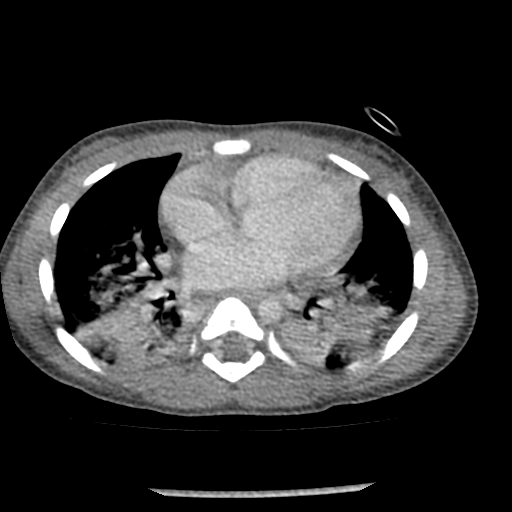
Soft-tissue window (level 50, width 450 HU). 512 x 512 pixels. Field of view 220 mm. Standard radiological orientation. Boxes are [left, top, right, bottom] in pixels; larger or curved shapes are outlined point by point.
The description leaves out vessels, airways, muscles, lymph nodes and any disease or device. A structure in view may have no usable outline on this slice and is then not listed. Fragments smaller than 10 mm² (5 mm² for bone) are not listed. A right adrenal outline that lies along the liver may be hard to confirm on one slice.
Axial CT, female aged 3, with intravenous and oral contrast.
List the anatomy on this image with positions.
| Label | Position |
|---|---|
| Right lung | outline 173,154 179,158 157,201 161,243 149,248 142,239 142,233 135,230 130,238 135,248 133,256 123,254 118,261 102,265 89,277 89,317 79,319 70,328 58,298 55,280 58,239 70,211 88,190 112,172 138,160; [118, 261, 134, 272] |
| Heart | outline 264,152 309,160 355,185 360,230 354,246 345,260 325,275 241,291 210,292 189,286 181,272 184,245 170,231 160,211 160,197 165,185 175,173 189,166 |
| Spinal canal | [216, 332, 248, 359] |
| Left lung | outline 363,185 368,186 386,202 401,223 409,244 412,263 411,289 401,311 373,290 377,285 376,281 360,279 342,270 362,240 360,190 |
| Bones | [39, 259, 53, 301]; [50, 203, 69, 235]; outline 58,328 61,328 72,336 87,351 90,358 100,369 99,371 93,370 85,366 69,353 58,338; [84, 163, 115, 185]; [190, 340, 195, 352]; outline 228,297 237,298 248,308 255,322 263,332 263,336 260,340 245,336 234,329 228,330 211,339 204,339 201,336 201,333 207,325 207,321 216,306; outline 257,351 264,356 262,363 235,381 230,381 222,377 202,361 206,353 211,353 221,363 239,362 244,364; [214, 140, 249, 154]; outline 270,332 273,334 273,337 280,349 289,358 292,364 278,357 271,351 268,342; [329, 154, 368, 178]; outline 413,313 417,315 417,321 413,331 395,353 381,361 380,360 382,358 386,344 405,319; [387, 194, 409, 224]; [414, 250, 427, 288] |
| Skin surface | outline 159,119 220,124 314,121 354,128 388,143 429,185 471,267 477,289 477,312 471,333 461,350 432,377 399,393 295,416 168,415 105,401 42,371 20,349 1,304 4,300 0,272 1,238 42,177 74,144 106,128 |